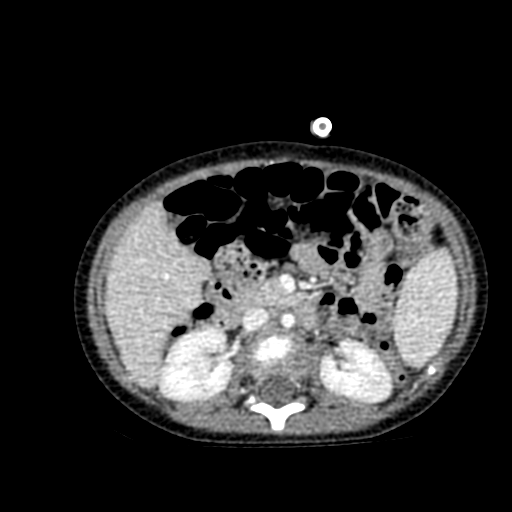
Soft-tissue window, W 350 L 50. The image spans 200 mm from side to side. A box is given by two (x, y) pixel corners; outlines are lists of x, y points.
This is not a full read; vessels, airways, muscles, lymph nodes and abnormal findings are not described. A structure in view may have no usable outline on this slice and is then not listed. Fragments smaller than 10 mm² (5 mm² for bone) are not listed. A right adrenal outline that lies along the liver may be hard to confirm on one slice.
Pediatric CT, axial slice, girl, younger than 2 years, with intravenous contrast.
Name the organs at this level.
Spinal canal, liver, spleen, pancreas, duodenum, small intestine, large intestine, right kidney and left kidney.
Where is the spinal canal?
Outline (275, 375) (286, 377) (293, 386) (293, 393) (290, 398) (286, 402) (280, 404) (275, 404) (268, 401) (262, 395) (261, 392) (261, 386) (263, 382) (267, 378).
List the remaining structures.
- Liver: outline (155, 200) (161, 206) (171, 237) (202, 258) (208, 269) (187, 307) (169, 325) (163, 338) (157, 380) (147, 390) (134, 380) (118, 354) (105, 310) (104, 292) (110, 261) (121, 235) (129, 223); 16.8 cm²
- Spleen: outline (441, 248) (449, 250) (455, 267) (455, 318) (437, 353) (425, 364) (410, 368) (401, 358) (394, 337) (396, 307) (409, 272); 8.6 cm²
- Pancreas: (264, 279)-(283, 290)
- Duodenum: outline (255, 291) (287, 292) (299, 293) (303, 295) (314, 307) (317, 313) (316, 324) (311, 327) (306, 327) (300, 323) (298, 316) (292, 310) (274, 304) (251, 305) (245, 309) (242, 309) (240, 307) (240, 302) (243, 297) (246, 294); 2.1 cm²
- Small intestine: outline (361, 194) (370, 200) (397, 244) (413, 248) (431, 244) (433, 248) (406, 268) (395, 295) (389, 331) (378, 333) (370, 341) (349, 335) (334, 339) (322, 331) (321, 315) (314, 300) (324, 290) (350, 290) (357, 282) (354, 274) (346, 268) (309, 273) (288, 259) (267, 260) (249, 251) (242, 239) (255, 232) (271, 236) (279, 234) (290, 222) (288, 206) (317, 200) (322, 200) (335, 217) (346, 220); 19.2 cm²
- Large intestine: outline (275, 161) (321, 165) (326, 170) (346, 168) (358, 175) (362, 184) (350, 212) (345, 217) (338, 216) (322, 197) (308, 202) (287, 203) (288, 221) (279, 231) (269, 233) (259, 228) (239, 240) (247, 252) (262, 262) (265, 276) (261, 283) (244, 288) (236, 298) (223, 304) (226, 325) (198, 327) (168, 341) (171, 327) (204, 299) (213, 267) (174, 235) (162, 204) (164, 194) (214, 174); outline (372, 181) (382, 181) (401, 190) (412, 192) (425, 202) (432, 219) (431, 234) (425, 243) (410, 245) (401, 242) (396, 237) (390, 226) (382, 219) (374, 202) (363, 192) (364, 186); outline (383, 335) (389, 337) (397, 357) (409, 376) (408, 381) (401, 386) (396, 384) (391, 368) (376, 346) (375, 343) (377, 338); 28.1 cm²
- Right kidney: outline (201, 330) (219, 330) (225, 335) (222, 354) (231, 362) (231, 373) (226, 386) (217, 395) (197, 401) (179, 401) (164, 396) (160, 392) (159, 382) (166, 355) (178, 340); 6.3 cm²
- Left kidney: outline (346, 338) (357, 340) (370, 347) (387, 368) (391, 377) (392, 390) (391, 394) (383, 401) (361, 403) (344, 399) (331, 393) (321, 381) (319, 374) (321, 358) (329, 354) (337, 361) (340, 360) (344, 354) (339, 345); 5.2 cm²
- Bones: outline (261, 402) (275, 409) (279, 409) (285, 405) (294, 402) (303, 404) (304, 407) (299, 411) (291, 413) (285, 419) (283, 427) (281, 429) (276, 430) (272, 428) (270, 420) (265, 415) (251, 409) (251, 407) (254, 404) (258, 404); (428, 367)-(434, 373)
- Skin surface: outline (270, 139) (348, 146) (400, 162) (448, 194) (467, 215) (481, 242) (488, 271) (489, 298) (477, 345) (453, 383) (430, 408) (373, 442) (315, 448) (214, 448) (197, 445) (151, 425) (118, 402) (94, 374) (78, 340) (72, 305) (74, 275) (84, 244) (108, 206) (143, 177) (174, 160) (219, 146)